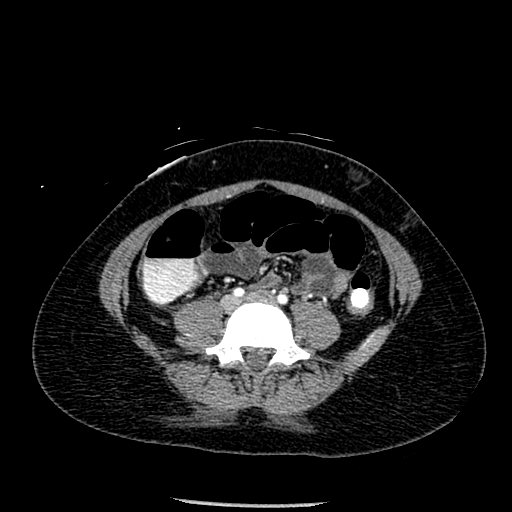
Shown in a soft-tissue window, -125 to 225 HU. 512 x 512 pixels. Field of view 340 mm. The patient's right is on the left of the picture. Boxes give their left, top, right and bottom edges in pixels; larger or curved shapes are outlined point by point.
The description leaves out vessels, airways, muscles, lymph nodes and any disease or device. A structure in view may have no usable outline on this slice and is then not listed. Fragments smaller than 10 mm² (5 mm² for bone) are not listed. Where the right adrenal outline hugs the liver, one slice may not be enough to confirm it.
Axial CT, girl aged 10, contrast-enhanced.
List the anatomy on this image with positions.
| Organ or tissue | Where |
|---|---|
| Small intestine | outline (254, 190) (300, 196) (327, 213) (340, 212) (359, 221) (366, 237) (366, 250) (338, 297) (291, 293) (290, 287) (300, 275) (305, 257) (299, 252) (266, 257) (249, 279) (208, 270) (203, 253) (220, 237) (220, 209) (232, 198); outline (270, 270) (272, 270) (282, 278) (281, 283) (279, 285) (267, 288) (255, 288) (254, 285); 51.6 cm² |
| Large intestine | outline (182, 208) (196, 210) (205, 222) (200, 261) (207, 276) (198, 287) (165, 305) (155, 305) (138, 288) (138, 263) (146, 239) (153, 229) (166, 216); left=345, top=271, right=374, bottom=318; 27.6 cm² |
| Bones | outline (254, 302) (272, 305) (283, 313) (290, 325) (294, 343) (309, 354) (307, 358) (297, 359) (289, 364) (273, 362) (271, 360) (276, 352) (273, 347) (241, 346) (239, 348) (242, 358) (240, 360) (223, 363) (215, 353) (206, 352) (207, 348) (217, 345) (222, 340) (232, 314) (242, 305) |
| Skin surface | outline (253, 138) (309, 142) (364, 164) (408, 202) (461, 271) (481, 316) (485, 333) (485, 364) (467, 399) (441, 428) (407, 445) (354, 457) (214, 453) (143, 443) (97, 431) (67, 415) (43, 391) (32, 361) (34, 326) (50, 286) (72, 253) (137, 184) (164, 164) (205, 148) |